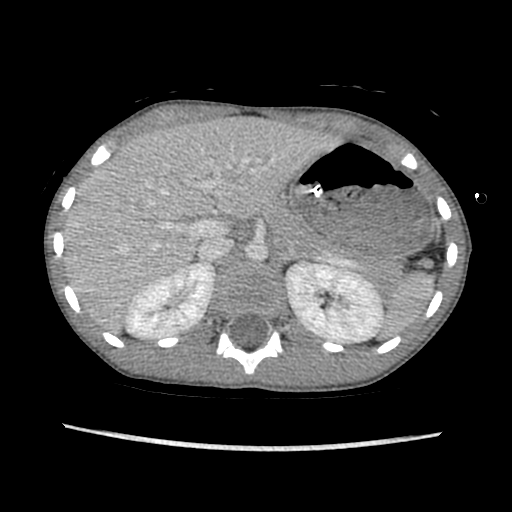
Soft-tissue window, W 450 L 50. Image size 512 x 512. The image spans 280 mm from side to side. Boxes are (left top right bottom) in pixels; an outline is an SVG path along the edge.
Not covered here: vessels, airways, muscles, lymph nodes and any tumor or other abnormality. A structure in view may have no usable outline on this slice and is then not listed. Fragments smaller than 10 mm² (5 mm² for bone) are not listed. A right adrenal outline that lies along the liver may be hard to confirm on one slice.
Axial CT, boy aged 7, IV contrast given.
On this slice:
Vertebral canal: (232 317 266 346). The liver is at outline M236 116L280 120L327 130L342 137L305 162L276 198L262 209L248 215H217L196 220L191 227L195 257L155 275L139 287L123 307L120 333L111 332L88 312L68 277L65 228L79 190L106 159L142 133L187 122Z. Spleen at outline M408 272H421L427 274L433 280V290L429 300L420 315L404 331L387 339H378L396 285L399 279Z. Stomach at outline M348 138L392 159L409 172L427 193L434 209L435 223L429 241L419 251L383 259L354 255L321 239L295 211L289 196L294 178L318 155Z. The pancreas is at outline M278 200H282L299 222L312 235L330 247L334 251V254L321 258L309 257L294 251L284 244L273 233L264 217L265 210Z; outline M369 264L385 265L394 267L399 270V273L395 280L389 298L386 302H384L373 283L361 272L362 267Z. Right kidney: outline M197 262L208 263L215 271L213 290L202 318L187 329L163 337L142 339L131 335L125 327V313L136 293L156 278Z. Left kidney: outline M298 262L337 266L363 276L376 290L383 306V319L378 331L368 339L350 343L330 341L310 331L294 313L286 288V273Z. Bone at (53 232 63 257); (62 187 76 210); (64 286 79 312); (91 145 109 165); (103 332 123 347); (158 337 177 347); outline M274 333L278 335L282 350L280 352L279 351L275 357H264L254 368L252 373H247L244 367L235 358L224 357L222 353H217L220 336L222 334H225L227 336L235 348L247 354H251L264 347Z; (323 341 342 352); (377 337 400 353); (402 153 416 168); (426 292 442 316); (437 197 451 219); (447 243 457 266). The body surface (skin) is at outline M177 98L250 106L341 108L374 118L410 141L454 193L465 216L471 242L463 289L452 312L434 336L400 367L375 383L356 389L316 393H277L149 382L117 372L94 353L66 320L50 287L44 256L48 208L65 175L97 138L140 108Z.